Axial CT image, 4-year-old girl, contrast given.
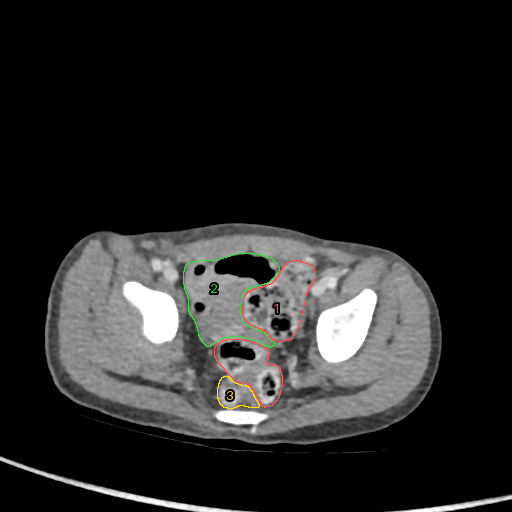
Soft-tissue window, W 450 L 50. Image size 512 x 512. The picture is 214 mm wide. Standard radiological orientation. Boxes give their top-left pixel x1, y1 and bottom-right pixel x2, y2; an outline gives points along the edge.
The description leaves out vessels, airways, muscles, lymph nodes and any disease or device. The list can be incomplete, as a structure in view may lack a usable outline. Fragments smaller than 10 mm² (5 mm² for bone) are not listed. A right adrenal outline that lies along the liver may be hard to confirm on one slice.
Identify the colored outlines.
1: large intestine
2: small intestine
3: rectum
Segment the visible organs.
Small intestine: outline [242, 252, 270, 257, 279, 267, 269, 282, 247, 289, 240, 304, 243, 321, 264, 332, 275, 343, 269, 347, 252, 339, 231, 336, 206, 346, 188, 311, 188, 298, 183, 284, 184, 267, 192, 261, 215, 260]; 10.3 cm²
Large intestine: outline [226, 339, 249, 340, 267, 349, 268, 359, 266, 362, 269, 365, 277, 365, 282, 375, 280, 394, 272, 405, 262, 406, 249, 385, 235, 381, 217, 362, 214, 356, 214, 347, 217, 343]; outline [293, 260, 311, 264, 315, 271, 315, 278, 306, 293, 301, 320, 295, 334, 291, 339, 277, 341, 244, 319, 243, 297, 248, 291, 271, 283, 282, 267]; 11.4 cm²
Rectum: x1=217 y1=376 x2=259 y2=408; 1.7 cm²
Bones: x1=123 y1=282 x2=178 y2=343; x1=216 y1=410 x2=266 y2=424; outline [365, 289, 374, 292, 376, 302, 364, 340, 347, 359, 339, 362, 329, 362, 318, 349, 316, 337, 318, 319, 325, 310, 351, 300]
Skin surface: outline [221, 223, 277, 226, 323, 238, 366, 244, 390, 251, 410, 264, 433, 295, 441, 328, 435, 376, 419, 404, 397, 422, 357, 437, 316, 445, 255, 445, 187, 437, 132, 424, 83, 407, 64, 395, 48, 368, 44, 328, 50, 288, 68, 252, 83, 238, 97, 232, 139, 233]